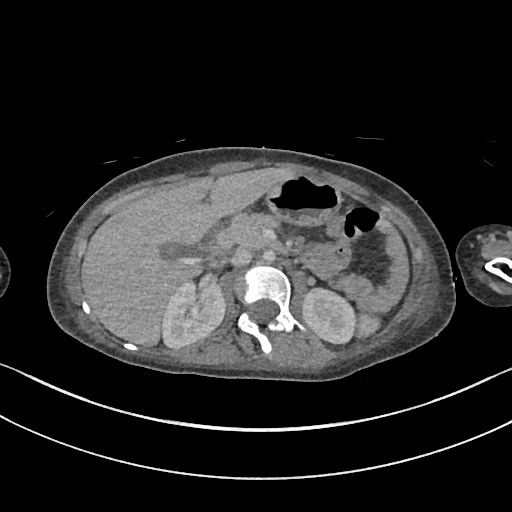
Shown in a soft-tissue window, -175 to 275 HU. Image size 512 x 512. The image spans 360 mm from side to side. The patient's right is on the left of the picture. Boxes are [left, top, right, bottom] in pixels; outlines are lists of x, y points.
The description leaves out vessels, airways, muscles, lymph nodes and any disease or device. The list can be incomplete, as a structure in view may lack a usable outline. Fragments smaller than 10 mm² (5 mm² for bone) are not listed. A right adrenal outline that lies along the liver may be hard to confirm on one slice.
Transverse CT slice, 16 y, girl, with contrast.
Structures:
| Label | Position |
|---|---|
| Liver | outline 265,168 286,168 295,174 280,179 246,207 220,217 200,239 174,239 156,245 157,255 164,262 203,267 195,278 183,281 169,296 156,344 142,345 130,341 102,323 84,290 82,263 93,234 106,220 136,202 169,190; 75.3 cm² |
| Gallbladder | [158, 241, 206, 264]; 4.7 cm² |
| Stomach | outline 298,175 316,178 334,186 339,191 340,204 338,209 321,224 307,226 287,223 266,206 266,196 274,186; 14.5 cm² |
| Pancreas | [216, 212, 284, 252]; 9.3 cm² |
| Duodenum | [208, 235, 227, 269]; 2.2 cm² |
| Small intestine | outline 360,205 374,209 390,221 401,236 409,257 410,273 405,292 390,311 383,313 358,309 348,296 328,285 307,268 300,258 303,248 309,242 339,240 344,234 346,213 with a hole 375,227 384,233 385,249 390,261 390,278 378,288 366,277 338,274 349,265 351,244; 27.9 cm² |
| Large intestine | [326, 215, 343, 237]; [354, 313, 383, 339]; 4.7 cm² |
| Right kidney | outline 186,282 193,282 197,295 201,294 211,282 215,283 223,295 225,310 221,322 211,332 183,347 170,348 165,345 162,339 164,312 175,291; 15.4 cm² |
| Left kidney | [302, 288, 354, 344]; 11.2 cm² |
| Bones | [83, 303, 89, 312]; [126, 344, 134, 349]; outline 243,314 245,314 248,319 256,325 258,331 266,337 271,347 269,351 264,351 260,341 253,334 243,330 240,327 238,321; outline 258,266 268,266 280,271 289,283 289,302 287,308 296,322 289,330 272,329 270,327 271,325 275,326 278,324 277,317 280,312 279,305 273,299 270,297 261,297 248,302 245,298 248,289 246,275 251,269; [485, 258, 510, 281] |
| Skin surface | outline 224,146 275,148 331,158 371,170 402,188 430,218 448,252 456,298 446,325 430,340 403,355 340,379 311,383 162,373 109,357 65,332 50,311 46,284 56,244 77,210 107,182 141,164 177,152; outline 489,224 511,227 511,305 506,307 487,305 473,297 467,291 457,263 457,246 461,239 471,230 |